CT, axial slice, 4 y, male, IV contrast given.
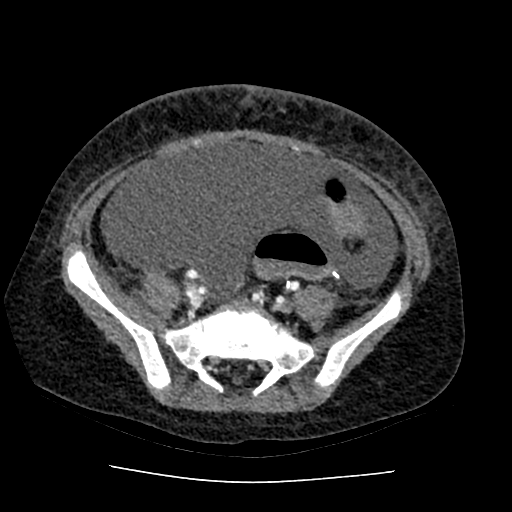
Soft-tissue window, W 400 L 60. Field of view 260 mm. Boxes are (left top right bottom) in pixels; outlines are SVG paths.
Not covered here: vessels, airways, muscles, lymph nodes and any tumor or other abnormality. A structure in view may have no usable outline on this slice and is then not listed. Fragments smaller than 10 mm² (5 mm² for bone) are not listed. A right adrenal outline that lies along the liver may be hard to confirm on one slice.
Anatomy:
Large intestine: outline M280 229L300 230L316 238L331 260L332 274L320 281H308L291 275L275 281L256 277L253 267V252L256 242L266 232Z; outline M329 177H338L342 180L363 215L367 224L368 233L362 240L355 242L348 241L340 237L336 232L328 212L323 190L324 181Z; 13.8 cm²
Bones: outline M79 251L84 255L100 289L111 303L130 320L151 332L169 376V382L163 387L157 388L149 382L136 341L120 320L69 278L68 262Z; outline M226 310L239 314L251 311L259 314L271 325L275 324L277 332L281 329L308 345L313 356L298 369L280 376L255 395L254 390L273 367L269 360L206 355L199 362L221 386L220 391L184 364L166 342L165 336L169 331L181 330Z; outline M395 293L400 297V309L397 315L370 332L353 349L344 362L339 375L332 383L323 386L317 382L316 378L326 361L331 347L369 322Z
Skin surface: outline M213 84L277 88L343 106L389 134L427 174L445 206L455 238L464 325L463 350L457 369L446 387L430 402L408 413L326 437L220 445L181 439L133 421L89 411L52 395L34 380L16 343L4 296L56 180L76 153L125 110L168 92Z